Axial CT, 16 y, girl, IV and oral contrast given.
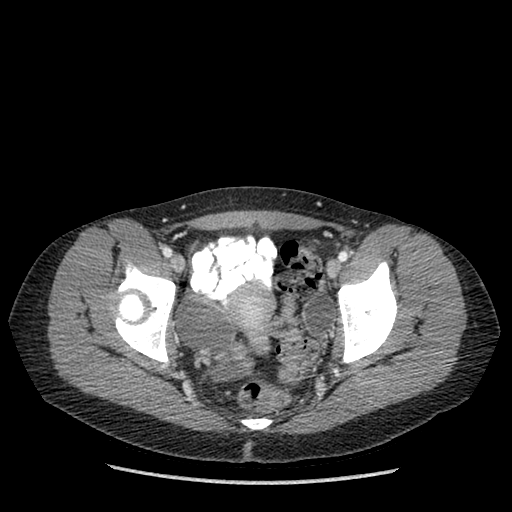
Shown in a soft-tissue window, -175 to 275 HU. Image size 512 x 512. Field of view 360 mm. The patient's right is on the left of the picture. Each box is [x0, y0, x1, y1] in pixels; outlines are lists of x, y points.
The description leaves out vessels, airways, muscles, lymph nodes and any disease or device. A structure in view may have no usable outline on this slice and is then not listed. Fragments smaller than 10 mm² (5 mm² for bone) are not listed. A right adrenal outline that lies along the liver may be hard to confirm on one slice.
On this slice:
Right femoral head: outline 128,296 135,296 142,305 142,312 137,319 128,319 121,311 122,301. Gonads (ovaries): outline 188,296 197,296 208,300 227,314 233,327 233,340 225,354 218,357 206,355 188,347 180,339 175,326 175,315 181,301; outline 321,291 327,292 333,301 335,307 335,321 332,328 326,334 319,336 308,331 303,320 302,311 306,302 313,295. Small intestine at outline 248,234 255,239 267,236 275,246 273,286 270,287 257,280 246,281 227,294 223,305 196,293 190,285 194,254 211,240. Uterus and cervix at outline 248,284 264,286 272,292 274,297 275,306 268,326 270,347 266,355 253,352 246,336 236,323 227,306 229,296 238,288. Rectum: outline 254,379 264,380 283,388 292,396 291,402 284,407 270,412 253,413 245,411 238,403 237,392 246,382. Large intestine: outline 289,238 304,240 317,249 324,266 324,279 321,286 305,296 297,306 297,315 304,334 312,336 318,343 317,359 302,380 284,385 278,379 280,366 271,324 282,310 282,299 275,283 275,275 284,268 279,258 279,247. Other bones at outline 134,267 145,274 166,278 176,287 165,332 167,361 153,359 130,347 115,326 115,321 118,319 127,325 140,324 157,309 147,298 146,293 137,287 131,287 123,292 118,291 120,284 127,277 126,270; outline 257,418 265,418 271,420 271,422 261,429 252,429 242,422 242,420 244,419; outline 382,262 387,264 390,284 394,292 397,306 395,320 385,341 374,352 353,362 345,362 338,292 344,284 367,279 with a hole 376,306 379,310 372,316 364,313 367,309. Outer skin contour: outline 233,186 269,186 318,194 412,224 457,249 481,279 493,304 498,326 491,354 469,395 452,409 416,429 371,449 340,457 271,464 196,461 148,451 110,437 49,403 24,363 10,324 14,300 38,256 60,236 104,216.